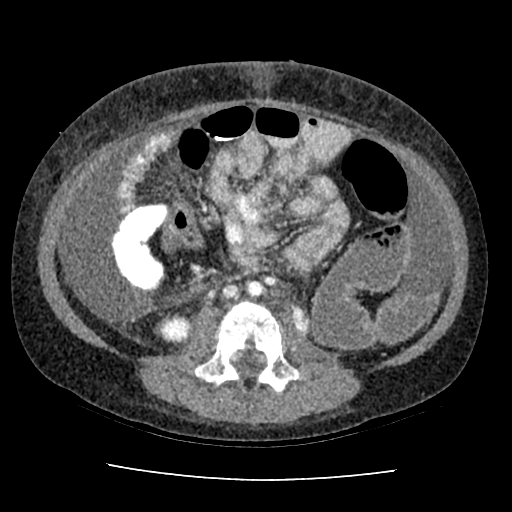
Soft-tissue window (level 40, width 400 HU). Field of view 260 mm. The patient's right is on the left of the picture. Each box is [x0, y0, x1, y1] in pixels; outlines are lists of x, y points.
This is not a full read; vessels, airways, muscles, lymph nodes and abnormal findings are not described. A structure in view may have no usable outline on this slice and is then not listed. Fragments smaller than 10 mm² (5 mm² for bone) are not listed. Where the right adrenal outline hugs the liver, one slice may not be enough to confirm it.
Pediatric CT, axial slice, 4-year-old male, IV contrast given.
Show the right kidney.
At [159, 316, 191, 342].
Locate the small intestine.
Outline 173,126 177,128 171,148 150,165 137,189 140,206 156,203 168,205 157,231 147,241 150,252 163,264 165,275 157,288 147,292 134,287 122,276 112,253 111,234 119,219 115,192 120,174 135,150 155,132; outline 234,104 292,108 341,122 351,133 325,169 347,205 351,223 334,249 304,276 298,275 278,254 270,258 260,273 238,271 227,253 218,207 202,194 215,143 195,120 212,110.
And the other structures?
- Large intestine: [160, 196, 207, 255]; [174, 124, 212, 173]; outline 361,135 383,142 405,169 409,197 401,220 409,232 410,255 402,276 389,291 356,290 355,299 368,312 372,324 376,322 380,303 397,291 415,294 438,291 440,304 431,319 404,341 394,345 375,343 349,351 317,343 313,338 310,312 319,284 346,248 364,232 386,222 358,204 350,186 338,172 344,148
- Skeleton: outline 242,302 263,307 278,326 282,356 298,373 298,377 289,379 280,391 268,383 259,381 259,375 268,364 267,357 262,350 245,344 228,360 238,376 236,379 225,380 218,384 206,380 195,372 199,366 214,356 225,316 234,306
- Outer skin contour: outline 227,61 301,62 369,82 417,111 458,157 473,187 481,215 488,261 487,288 472,351 456,378 432,398 404,411 323,436 269,442 217,441 168,433 108,413 53,383 29,358 18,334 12,307 12,249 20,205 38,164 58,136 80,114 116,88 171,68